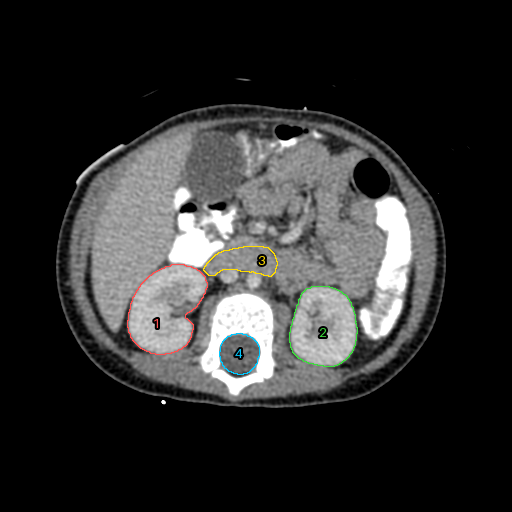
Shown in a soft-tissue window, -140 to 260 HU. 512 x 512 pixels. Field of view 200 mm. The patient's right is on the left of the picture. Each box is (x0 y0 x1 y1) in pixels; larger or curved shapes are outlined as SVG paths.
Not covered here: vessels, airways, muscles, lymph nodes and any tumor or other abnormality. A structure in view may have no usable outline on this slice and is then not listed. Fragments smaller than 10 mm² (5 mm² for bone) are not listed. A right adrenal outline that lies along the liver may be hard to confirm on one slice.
Pediatric CT, axial slice, boy under 2 years old, with intravenous and bladder contrast.
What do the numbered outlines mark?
1: right kidney
2: left kidney
3: duodenum
4: spinal canal
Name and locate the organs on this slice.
Spinal canal: outline M236 333H242L252 337L259 346V356L257 363L249 372L243 374H237L228 371L222 365L219 356L220 345L222 341L227 336Z
Liver: outline M186 132L195 134L183 153L173 191V227L169 244L160 263L133 290L119 328L114 333L100 314L91 284V248L98 217L118 179L143 150Z
Gallbladder: outline M207 130H219L235 138L243 154L244 171L239 184L232 192L211 201H202L196 198L188 187L183 162L193 140Z
Pancreas: (226 234 258 248)
Duodenum: outline M243 246L268 247L274 253L277 261L275 272L271 276H268L252 271L223 269L215 275H208L203 270L206 263L218 252Z
Small intestine: (174 179 191 210); outline M310 139L321 142L331 154L346 146L360 148L380 160L393 178L391 192L373 201V222L383 233L384 246L371 292L362 299H351L339 287L331 285L311 283L292 295H282L276 289L273 278L278 269V259L274 249L290 245H302L310 252L313 249L317 203L311 190L305 193L301 209L294 217L286 212L278 217L249 216L235 195L244 180L262 170L268 157L281 156L289 148Z
Large intestine: outline M227 196H232L241 204L244 219L223 247L213 253L200 268L188 263L166 262L164 258L172 240L175 212L179 206L192 198L208 203Z; outline M280 121L310 126L323 132L328 138L325 141L314 137L304 139L287 147L280 154H270L265 158L260 170L255 175L245 177L246 162L244 151L234 133L243 127L266 131L274 123Z; outline M390 194L401 199L409 215L413 266L398 322L384 339L369 342L360 330L358 309L374 294L378 268L385 251L384 232L374 220V203Z
Right kidney: outline M171 264L196 268L205 276L207 287L197 306L185 315L193 324L187 344L171 353H150L140 348L130 337L127 327L130 303L140 284L149 275Z
Left kidney: outline M311 286L335 288L347 296L353 307L357 327L355 345L349 356L334 366L303 361L290 347L289 332L298 299L301 293Z
Bones: outline M242 293L261 298L272 311L271 356L274 365L270 377L261 382L248 384L235 395L230 393L223 381L213 377L210 372L204 371L201 357L208 348L213 316L218 304L226 297Z with a hole M233 333H248L260 346L256 371L242 378H233L218 368L219 345L226 336Z
Skin surface: outline M230 103L319 111L363 127L404 162L426 188L438 210L444 234L446 267L433 326L412 359L395 376L367 394L337 402L289 407L177 401L133 389L106 374L83 351L69 327L57 287V244L69 200L83 172L108 151L174 115Z